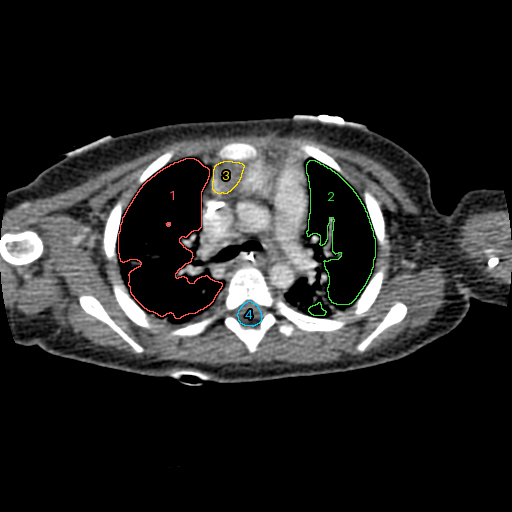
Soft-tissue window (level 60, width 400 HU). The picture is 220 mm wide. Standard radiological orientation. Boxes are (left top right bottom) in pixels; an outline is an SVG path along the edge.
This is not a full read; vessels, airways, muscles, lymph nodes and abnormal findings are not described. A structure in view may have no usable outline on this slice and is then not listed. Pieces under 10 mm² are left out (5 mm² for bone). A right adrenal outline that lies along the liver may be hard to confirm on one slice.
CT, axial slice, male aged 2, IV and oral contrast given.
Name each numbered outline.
1: right lung
2: left lung
3: thymus
4: spinal canal
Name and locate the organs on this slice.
Right lung: outline M185 158L198 160L209 169V176L201 192V227L179 239L193 256L175 276H184L193 283L207 275L221 282L222 286L209 305L175 318L170 312L160 316L147 310L131 294L128 274L141 263L136 259L120 261L118 233L122 217L142 185L163 168Z; 19.2 cm². The thymus is at (212 161 244 193); 1.5 cm². The spinal canal is at (237 301 262 326). Esophagus at (239 252 262 264). Left lung: outline M309 160L330 168L353 189L367 212L373 230V267L365 285L349 304H336L328 297L329 277L323 261L337 259L341 255L332 251L333 218H329L324 244H319L318 234L307 236L306 233L310 212L306 173Z; (308 302 326 315); 11.9 cm². The bones are at (0 231 42 264); outline M82 296H91L95 298L110 319L142 350L137 351L108 324L86 312L80 303V298Z; outline M119 204L121 212L119 224L115 237L113 255L109 257L104 249V234L110 214Z; outline M116 286L120 287L144 313L148 326L139 325L126 314L116 298L114 290Z; outline M167 153L171 155L168 160L148 177L140 181V177L144 171L158 158Z; (174 320 209 335); (221 144 255 159); outline M267 314H271L275 321L264 332L253 351L249 349L247 345L226 325L225 322L228 317H232L242 329L259 330L261 322Z; (226 269 272 309); outline M279 302H281L295 312L305 316L318 319L334 320L343 323L337 329L330 331H308L300 328L285 316L280 311L278 306Z; (281 327 290 334); (303 146 339 170); (356 272 382 314); outline M397 303H401L406 307V313L402 319L381 331L362 350L359 349V345L377 328L391 308Z; (365 194 384 242). The skin surface is at outline M297 115L342 118L391 140L422 166L433 194L442 204H451L477 190L498 194L510 207V296L477 305L447 333L399 359L350 371L253 382L228 383L141 375L55 355L16 336L1 305L0 278L1 208L16 190L73 150L109 136L177 123Z.